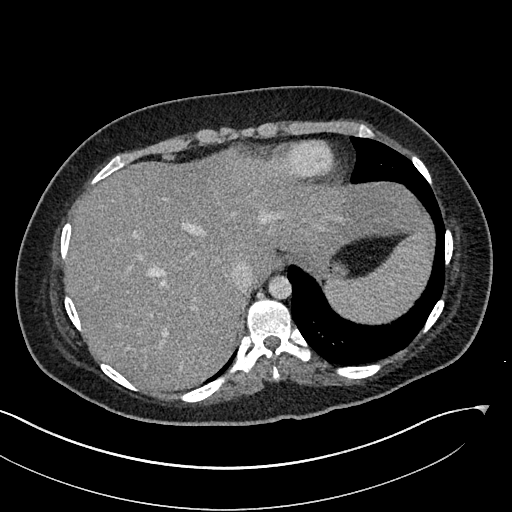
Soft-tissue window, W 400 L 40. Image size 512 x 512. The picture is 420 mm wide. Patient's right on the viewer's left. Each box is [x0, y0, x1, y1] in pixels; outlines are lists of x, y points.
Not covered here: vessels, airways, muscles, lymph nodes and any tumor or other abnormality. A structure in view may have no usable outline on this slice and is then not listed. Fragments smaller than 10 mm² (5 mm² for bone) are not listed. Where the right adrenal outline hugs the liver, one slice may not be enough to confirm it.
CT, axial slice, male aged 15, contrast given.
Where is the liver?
Outline 222,150 245,152 307,183 399,184 428,214 433,226 434,250 432,252 424,229 372,233 344,245 318,269 289,253 278,251 271,261 268,276 261,283 256,281 245,261 235,259 228,274 241,296 241,313 237,340 227,361 210,377 188,388 145,388 101,360 86,339 66,283 74,215 82,198 119,170 144,161 188,162.
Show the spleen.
Outline 421,231 426,235 431,267 422,290 401,314 386,323 363,324 347,319 334,310 323,289 327,281 356,279 370,274 400,242.
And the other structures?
Spinal canal: [264, 335, 279, 350]
Heart: [270, 139, 342, 181]
Esophagus: [272, 259, 284, 270]
Left lung: outline 352,138 374,140 398,152 429,185 444,230 443,287 420,329 402,349 372,361 337,363 323,357 300,332 292,316 289,268 294,266 310,276 331,310 340,318 362,326 390,326 405,316 424,293 436,255 436,225 413,191 404,183 389,179 356,183 352,180 358,153
Stomach: [318, 258, 348, 278]
Skeleton: [60, 224, 71, 257]; outline 67,297 72,301 74,305 80,322 79,329 75,326 66,310 64,302; outline 116,157 118,157 123,164 106,176 100,178 95,182 92,182 102,169; outline 102,364 108,365 115,370 127,380 135,389 130,389 112,379 102,370; outline 219,379 223,380 220,385 215,391 207,397 198,401 186,401 183,399 183,396 185,394; outline 262,300 277,302 286,309 289,320 289,334 291,335 297,330 306,344 297,343 290,336 287,340 296,346 300,352 307,351 309,357 303,360 287,351 281,351 277,354 275,351 281,340 277,335 270,334 263,339 264,346 272,353 269,357 263,353 247,371 242,369 232,371 238,359 238,351 242,340 251,335 248,324 249,310 256,302; [273, 368, 278, 377]; [338, 365, 379, 378]; outline 413,158 418,159 423,164 427,170 430,181 416,167 412,159; outline 440,300 443,302 443,307 434,322 425,331 424,330 427,320 434,307; [445, 231, 452, 262]
Outer skin contour: outline 275,86 332,86 373,96 415,121 457,166 485,217 493,257 487,305 467,349 445,367 370,401 313,417 254,425 163,425 140,421 105,409 47,375 32,357 24,339 16,309 15,280 22,239 42,194 58,169 92,134 135,110 180,98